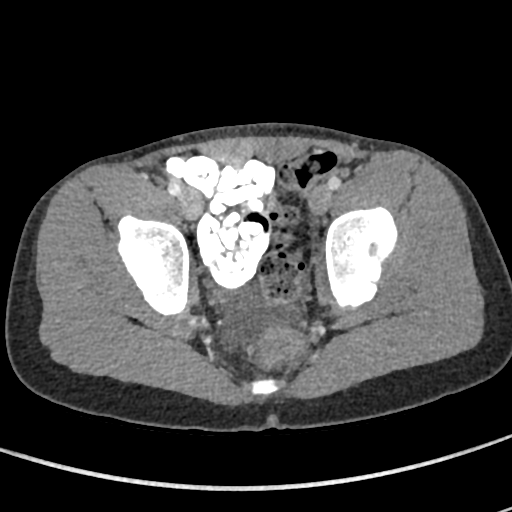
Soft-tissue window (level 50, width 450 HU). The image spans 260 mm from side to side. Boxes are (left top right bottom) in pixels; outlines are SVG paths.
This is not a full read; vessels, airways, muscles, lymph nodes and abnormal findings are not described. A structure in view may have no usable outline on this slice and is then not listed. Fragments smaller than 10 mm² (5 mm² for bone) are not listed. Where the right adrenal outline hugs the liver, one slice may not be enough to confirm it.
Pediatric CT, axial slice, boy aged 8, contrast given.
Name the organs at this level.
Small intestine, rectum and large intestine.
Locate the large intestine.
Outline M329 150L339 156V165L316 182L306 196L312 228L309 289L292 304L270 307L262 297L257 267L270 244L272 224L266 206L275 187L276 165L305 153L320 154Z.
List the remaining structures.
Small intestine: outline M186 154L207 156L226 165L255 159L273 167V187L264 206L269 223L267 248L257 260L253 276L239 287L225 289L217 286L202 259L197 242V224L208 211L209 201L196 188L170 175L165 169L168 159Z
Rectum: (254 325 309 371)
Bones: outline M127 215L170 224L182 235L188 251V288L187 301L180 312L165 315L153 308L127 270L118 251V224Z; (252 380 276 393); outline M376 207L386 209L393 219L397 232L394 246L380 263V276L375 282L376 291L373 296L354 307L341 306L332 293L327 272L325 246L328 230L333 221L345 213Z
Skin surface: outline M265 122L309 124L405 144L453 171L474 195L510 266V364L479 385L404 412L323 429H278L231 435L155 429L90 415L53 403L30 390L19 379L8 358L2 336V319L20 236L38 200L68 173L96 158L186 132Z